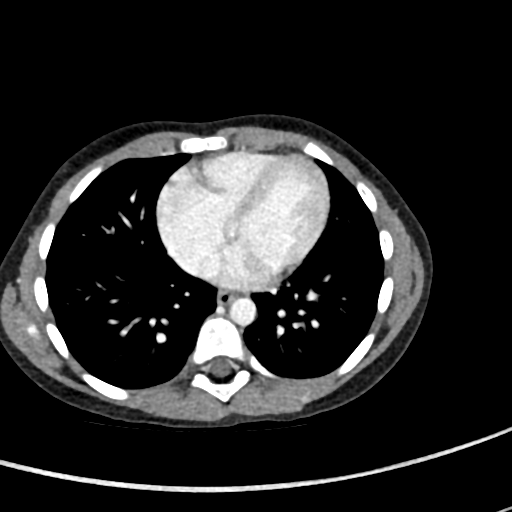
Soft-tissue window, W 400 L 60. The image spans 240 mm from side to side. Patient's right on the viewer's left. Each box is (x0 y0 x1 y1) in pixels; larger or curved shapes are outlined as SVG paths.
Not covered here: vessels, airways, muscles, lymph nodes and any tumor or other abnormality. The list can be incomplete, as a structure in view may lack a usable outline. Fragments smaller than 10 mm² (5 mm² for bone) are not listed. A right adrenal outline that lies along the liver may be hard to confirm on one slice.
Pediatric CT, axial slice, 5-year-old girl, with contrast.
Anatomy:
The vertebral canal is at (211 358 230 377). Right lung: outline M177 154L188 158L163 182L149 215L153 217L166 256L184 274L214 290L215 307L202 318L193 348L168 379L140 387L115 385L90 372L70 350L58 328L46 284L48 255L62 219L101 174L125 160H148Z with a hole M137 185L140 190L131 206L127 197Z with a hole M143 203L146 216L140 223L137 216Z with a hole M117 207L134 225L133 232H128L116 215Z with a hole M101 223L106 227L113 223L116 234L106 236L99 226Z with a hole M95 279L110 290L102 292L93 284Z with a hole M74 287H81L94 295L85 302L84 294L75 291Z with a hole M136 315H142L144 319L126 340L117 336L118 326H101L109 317L127 320Z with a hole M151 315L166 316L170 326L157 325V329L168 334V340L156 349L157 357L152 358L148 367L145 364L147 351L154 343L147 327V318Z with a hole M128 350L131 353L120 358L108 373L109 362L118 353Z. Left lung: outline M323 165L336 170L355 189L369 211L383 261L381 284L375 311L365 333L337 366L320 375H280L262 363L246 343L244 334L260 317L254 295L275 297L280 292H288L295 302L300 299V294L292 290L291 278L307 261L331 221L340 219L332 212V192Z with a hole M329 271L333 274L332 279L321 284L318 280Z with a hole M309 285L324 294L318 304L302 299Z with a hole M280 306L292 319L294 310L303 307L320 322L318 330L309 327L307 333L288 328L281 339L286 352L284 355L273 339V327L278 321L275 310Z. Heart: outline M229 152L302 154L319 168L327 185L329 207L321 231L290 274L268 290L228 288L189 273L172 257L160 235L157 204L170 177L189 162Z. Esophagus: (218 289 235 305). Bone at (34 277 47 310); (39 224 54 258); (46 324 67 357); outline M98 167L100 168V171L79 195L72 201H70L69 196L78 183L89 172Z; outline M85 374L90 375L107 384L123 390L127 396L123 399H115L104 395L92 387L84 379L83 376Z; (181 136 226 152); outline M243 370L249 374L247 381L225 401L221 400L206 390L194 386L192 384L194 377L197 374L205 376L213 384H229L234 380L235 376Z; (194 318 242 363); (250 357 270 375); (304 143 332 163); outline M370 334L373 335L372 342L361 359L350 370L344 373H340L339 370L346 360L360 343Z; (357 183 376 211); (378 278 393 312); (380 230 393 259). Body surface (skin): outline M251 114L301 118L334 133L387 178L419 222L431 254V285L419 326L398 361L368 390L322 413L290 421L251 423L199 432L177 431L95 415L56 398L37 385L1 350L0 262L1 254L13 241L52 176L81 148L124 126L149 121L201 122Z.